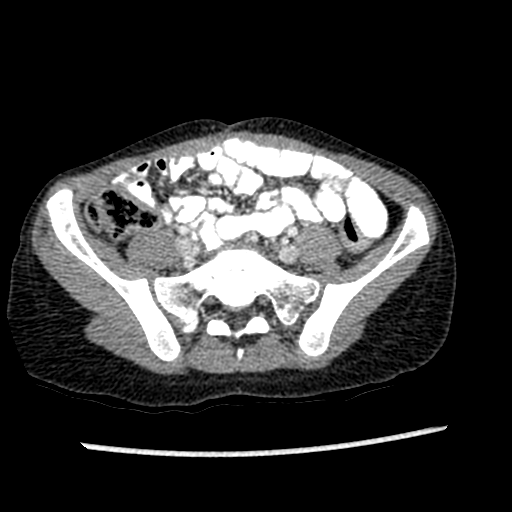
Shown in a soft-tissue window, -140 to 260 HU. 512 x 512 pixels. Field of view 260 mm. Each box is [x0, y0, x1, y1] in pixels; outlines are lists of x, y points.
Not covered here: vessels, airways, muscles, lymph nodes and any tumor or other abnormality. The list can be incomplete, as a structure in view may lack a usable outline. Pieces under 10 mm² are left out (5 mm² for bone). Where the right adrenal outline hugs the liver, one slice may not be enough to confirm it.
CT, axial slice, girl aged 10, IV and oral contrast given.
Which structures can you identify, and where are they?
Small intestine: outline 228,138 244,138 315,154 343,166 367,184 383,202 388,213 384,234 375,240 368,239 354,216 347,212 334,222 326,219 316,224 297,220 279,234 269,237 252,229 206,251 193,228 162,217 161,208 169,195 215,197 231,204 238,214 248,214 254,209 258,196 274,188 296,187 313,198 322,178 314,178 309,171 297,176 276,176 251,167 261,176 261,185 252,195 234,195 226,185 208,185 209,172 206,169 190,168 178,180 170,181 151,166 146,179 151,187 154,207 110,181 144,160 200,152
Large intestine: outline 105,186 112,186 147,206 160,217 163,224 162,228 154,233 143,232 119,241 108,239 93,232 86,222 83,207 92,195; [338, 215, 368, 253]
Bones: outline 60,190 71,193 79,230 102,263 126,281 144,281 152,297 155,296 155,280 185,276 223,250 252,250 290,275 311,277 317,287 315,295 306,310 291,323 280,319 264,294 238,306 228,305 215,295 208,295 201,301 196,324 189,331 179,317 160,305 179,345 173,359 162,359 151,349 138,319 115,288 58,238 47,203; [208, 320, 229, 334]; [244, 317, 267, 332]; outline 412,207 419,210 425,219 428,241 369,281 342,310 331,330 325,349 317,355 306,353 300,346 299,339 306,321 319,307 326,289 329,286 353,282 371,271 392,248
Skin surface: outline 256,117 286,118 322,130 401,166 428,189 447,223 456,265 451,322 436,354 412,371 354,389 303,398 227,397 178,407 149,407 77,393 46,383 32,374 12,332 7,297 22,224 41,189 70,168 177,124 199,119 230,122